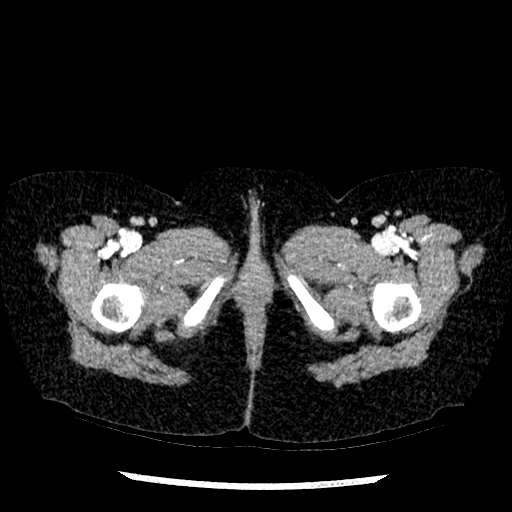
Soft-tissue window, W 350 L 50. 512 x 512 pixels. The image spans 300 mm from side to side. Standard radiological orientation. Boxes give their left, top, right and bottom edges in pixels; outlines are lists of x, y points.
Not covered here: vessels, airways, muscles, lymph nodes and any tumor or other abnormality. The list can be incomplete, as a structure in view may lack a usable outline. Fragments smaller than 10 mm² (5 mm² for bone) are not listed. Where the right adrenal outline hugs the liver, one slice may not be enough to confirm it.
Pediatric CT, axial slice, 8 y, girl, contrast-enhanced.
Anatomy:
The right proximal femur is at left=92, top=284, right=143, bottom=331; 6.7 cm². The left proximal femur is at left=371, top=283, right=420, bottom=331; 6.7 cm². The other bones are at outline (218, 277) (223, 279) (222, 284) (202, 319) (194, 325) (185, 325) (184, 316) (187, 313) (187, 311) (201, 297) (208, 286); outline (290, 275) (295, 276) (302, 283) (308, 293) (329, 315) (333, 321) (333, 327) (331, 329) (321, 329) (313, 323) (303, 304) (290, 285) (288, 280). The skin surface is at outline (225, 166) (297, 170) (313, 176) (337, 193) (377, 176) (415, 169) (467, 166) (494, 174) (510, 213) (510, 297) (489, 358) (469, 395) (461, 403) (414, 425) (359, 439) (314, 444) (271, 442) (242, 431) (194, 437) (148, 433) (82, 415) (46, 397) (26, 367) (1, 298) (1, 214) (12, 187) (33, 174) (95, 170) (124, 174) (168, 194) (176, 194) (200, 174).